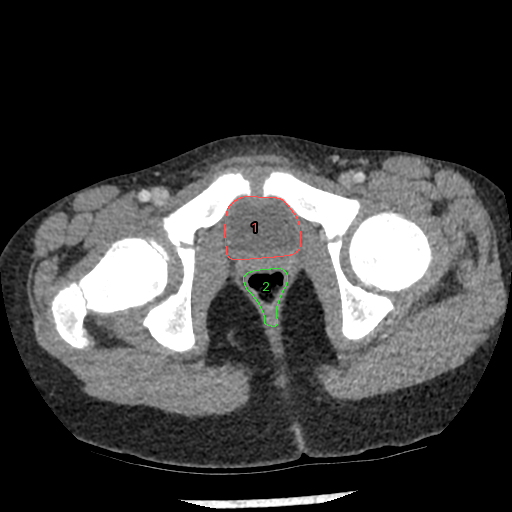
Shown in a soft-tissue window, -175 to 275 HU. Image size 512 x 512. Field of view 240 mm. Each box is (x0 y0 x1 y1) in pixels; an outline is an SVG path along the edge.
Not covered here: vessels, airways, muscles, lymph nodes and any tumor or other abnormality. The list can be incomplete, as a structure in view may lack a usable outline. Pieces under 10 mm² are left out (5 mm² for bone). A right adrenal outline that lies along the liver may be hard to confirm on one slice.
Axial CT, 7 y, female, contrast-enhanced.
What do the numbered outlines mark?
1: urinary bladder
2: rectum
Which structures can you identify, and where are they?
- Right proximal femur: outline M127 238H152L167 253L166 286L155 297L137 305L111 311L88 308L82 326L91 344L86 349H79L58 332L52 312L54 297L72 282L77 283L87 275L113 243Z; about 14.6 cm² on this slice
- Urinary bladder: outline M243 196L276 197L289 206L297 218L300 231V246L295 253L249 259H231L227 256L224 237L226 211L234 200Z; about 9.4 cm² on this slice
- Rectum: (243 268 287 326); about 3.5 cm² on this slice
- Left proximal femur: outline M383 212L399 214L415 223L431 250V258L424 274L400 290H385L368 285L356 274L350 260V242L358 227L367 218Z; about 11.0 cm² on this slice
- Other bones: outline M227 173L241 174L249 182L250 193L236 196L214 224L199 227L193 233L192 243L180 242L181 247L194 251L190 294L194 343L187 350L176 351L158 342L143 324L152 308L178 292L183 280V265L176 246L164 228V219Z; outline M273 172L288 173L317 189L356 200L359 204L358 212L340 237L336 235L328 239L320 223L300 216L281 197L271 194L264 196L263 185Z; outline M340 239L339 264L346 279L353 286H358L366 292L386 297L393 306L371 331L358 339H349L341 330L342 308L340 291L327 247L329 242H335Z
- Outer skin contour: outline M251 134L290 136L352 149L408 152L453 162L487 178L503 196L510 210V302L479 378L456 413L437 432L407 445L344 457H310L276 465L235 469L182 467L148 461L88 443L66 426L36 385L1 301V246L34 214L72 192L152 166L215 140Z